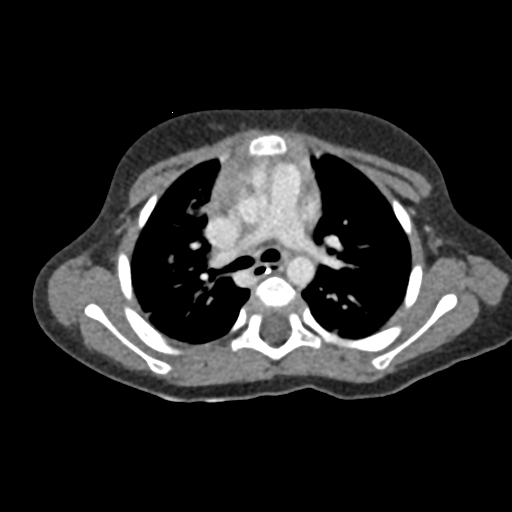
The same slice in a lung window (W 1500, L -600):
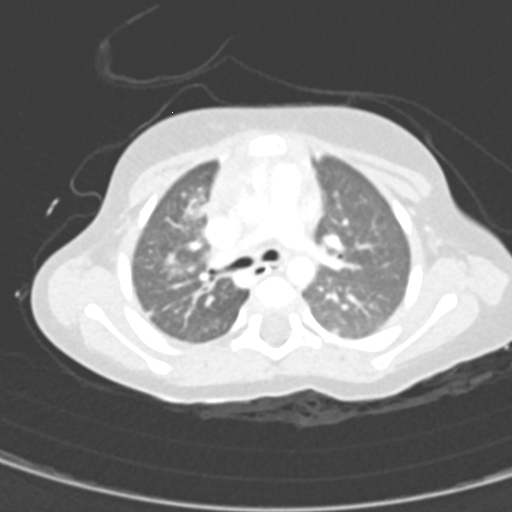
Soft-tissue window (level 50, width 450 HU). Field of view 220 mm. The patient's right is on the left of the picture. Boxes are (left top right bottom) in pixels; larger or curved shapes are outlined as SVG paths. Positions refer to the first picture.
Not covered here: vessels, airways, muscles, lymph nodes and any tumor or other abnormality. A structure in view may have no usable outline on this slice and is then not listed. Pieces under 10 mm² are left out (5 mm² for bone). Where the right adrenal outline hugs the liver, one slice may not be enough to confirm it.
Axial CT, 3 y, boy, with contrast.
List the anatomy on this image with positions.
Spinal canal: outline M275 310L282 312L287 317L290 324L289 336L284 341L277 343L269 341L264 336L260 328V324L263 318L269 312Z
Right lung: outline M210 161L216 162L217 170L208 197L202 194L194 196L185 209L192 219H204L199 236L187 247L192 251L205 244L208 247L202 257L204 269L198 275L201 286L192 294V300L195 302L200 295L210 292L221 278L230 279L237 288L247 290L249 294L223 334L207 341L191 342L169 335L150 319L152 313L142 307L136 294L132 262L138 240L162 197L189 170Z; (227 256 251 270)
Left lung: outline M323 152L351 160L375 182L389 201L412 251V266L399 309L380 330L358 339L343 338L324 329L301 297L302 289L318 265L331 261L312 238L320 214L312 158Z
Thymus: outline M295 148H303L307 152L311 172L316 183V191L312 195L306 197L300 196L302 172L296 163L284 160L262 159L249 167L250 186L248 188L243 186L240 189L233 204L224 208L215 199L213 193L214 187L222 167L233 157L281 156Z
Esophagus: (252 263 284 279)
Skeleton: outline M90 304H95L100 308L115 329L130 343L146 355L167 364L170 368L165 373H159L154 371L144 358L125 344L109 328L97 319H94L85 313L86 307Z; (118 254 131 298); outline M126 308L134 311L159 334L167 346L177 352L167 353L159 351L149 346L143 341L131 326L126 316Z; (139 196 156 226); outline M291 314H295L303 328L320 340L318 347L300 345L278 358H273L252 347H241L235 350L232 348V342L243 335L248 328L250 318L253 315L260 316L258 329L259 338L272 348L277 349L281 347L289 339L292 333V327L290 323Z; (233 309 246 329); outline M263 136H277L281 138L285 144V150L273 154L258 155L251 153L250 144L252 141Z; outline M273 277L282 279L295 292L294 296L284 305H266L256 294V289L258 286L268 278Z; outline M306 308L315 322L327 333L334 336L337 340L336 341H327L315 329L304 321L303 312Z; outline M393 327H398L399 333L390 343L378 350H364L357 347H351L342 343L363 340Z; outline M448 294H453L456 297V303L452 308L444 312L421 334L402 348L389 361L385 367L377 368L372 363L374 359L394 350L414 335L431 317L439 301L445 295Z; (393 201 410 232); (405 266 422 306)
Outer skin contour: outline M300 107L345 108L377 116L405 131L428 152L458 209L510 250V344L378 397L350 399L316 391H295L233 401L193 402L158 397L107 377L69 355L46 334L34 310L36 280L46 263L95 218L120 160L138 138L168 119L191 112Z